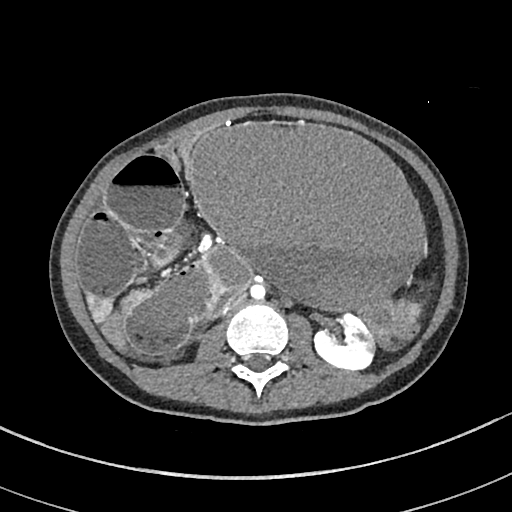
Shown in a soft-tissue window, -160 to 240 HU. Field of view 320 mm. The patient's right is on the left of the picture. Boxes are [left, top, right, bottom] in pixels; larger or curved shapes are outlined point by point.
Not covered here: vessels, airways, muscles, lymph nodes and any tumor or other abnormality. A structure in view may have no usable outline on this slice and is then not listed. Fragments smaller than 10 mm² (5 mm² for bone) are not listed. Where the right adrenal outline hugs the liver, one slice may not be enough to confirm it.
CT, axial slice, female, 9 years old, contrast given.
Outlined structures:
Small intestine: outline 142,154 164,159 177,173 183,190 183,214 194,224 197,239 174,261 157,268 150,261 154,243 143,236 133,237 131,244 144,266 113,297 112,310 120,310 121,298 132,288 151,291 196,260 202,265 211,291 208,309 211,321 208,326 179,359 161,365 140,363 120,355 100,333 84,302 74,259 80,230 87,217 102,206 106,186 124,166
Large intestine: outline 215,124 219,125 211,131 207,131 200,134 195,139 188,155 187,177 183,176 177,171 165,156 155,153 152,149 156,144 180,134; [357, 297, 418, 350]
Stomach: outline 253,122 335,128 370,142 393,160 413,196 424,236 423,252 417,265 395,291 371,303 343,311 309,304 269,280 209,223 192,190 190,160 193,148 200,138 209,133
Duodenum: [204, 245, 252, 317]
Spinal canal: [249, 356, 266, 371]
Left kidney: outline 344,313 349,313 359,319 370,332 374,340 375,348 373,356 369,364 363,369 347,369 334,365 325,360 318,353 314,345 314,337 321,331 327,333 331,340 339,346 349,345 353,341 365,342 367,340 365,334 357,326 346,324
Spleen: [405, 302, 419, 323]
Bones: [227, 304, 287, 354]; outline 278,362 285,364 287,366 287,369 283,370 278,375 270,378 264,384 259,396 254,385 250,381 239,377 232,370 233,367 242,365 253,372 260,373
Skin surface: outline 277,92 316,96 368,114 401,132 432,161 455,200 467,241 467,288 459,320 439,356 417,380 393,398 352,415 258,427 169,415 137,406 112,390 84,363 62,330 52,300 49,277 50,248 56,226 86,176 124,140 206,100